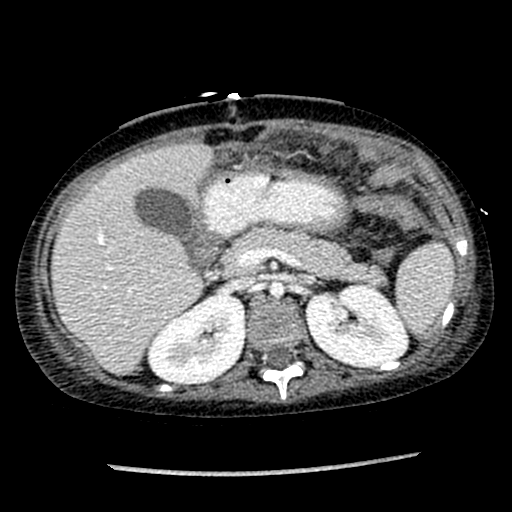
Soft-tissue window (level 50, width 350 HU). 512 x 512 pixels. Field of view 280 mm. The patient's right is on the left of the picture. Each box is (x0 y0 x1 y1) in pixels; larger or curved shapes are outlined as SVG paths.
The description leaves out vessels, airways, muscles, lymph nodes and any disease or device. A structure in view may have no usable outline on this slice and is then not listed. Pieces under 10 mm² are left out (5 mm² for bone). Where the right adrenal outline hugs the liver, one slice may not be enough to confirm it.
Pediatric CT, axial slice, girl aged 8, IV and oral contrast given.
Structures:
- Spinal canal: (265 342 291 368)
- Liver: outline M188 142L205 143L213 150V161L198 184V208L196 210L181 192L172 187L144 185L133 192L132 209L141 226L174 238L183 245L191 265L202 278L203 291L193 303L169 318L152 334L132 371L124 375L111 373L66 328L57 311L50 275L56 237L72 209L106 171L153 150Z; 66.5 cm²
- Gallbladder: (134 188 194 239); 6.8 cm²
- Spleen: outline M435 241L443 242L449 249L453 263V281L447 299L431 327L427 332L414 333L407 327L398 309L395 293L396 277L401 263L411 252Z; 12.1 cm²
- Stomach: outline M242 166L300 170L332 182L341 189L347 202L345 223L327 233L275 224H254L227 239L213 237L201 219L202 187L213 174Z; 25.4 cm²
- Pancreas: outline M258 226H274L338 242L347 249L354 262L378 266L385 273L387 283L381 287L321 277L293 255L271 247L252 248L239 257L243 268L251 269L261 265V271L248 275L219 276L215 269L216 261L240 234Z; 14.6 cm²
- Duodenum: (188 235 220 266); 2.4 cm²
- Right kidney: outline M220 294L238 299L244 310V341L233 365L221 375L201 384L175 383L156 375L147 358L148 347L154 337L180 314Z; 19.4 cm²
- Left kidney: outline M355 285L374 287L397 314L408 340L407 349L399 357L371 367L351 365L328 354L312 337L306 313L310 298L326 292L340 294Z; 18.9 cm²
- Bones: outline M294 364L298 365L301 368L302 373L301 375L292 376L287 381L285 388V397L282 398L278 385L274 381L265 380L263 377L264 372L268 369L283 371Z; (381 361 398 369); (442 303 453 323); (456 240 466 254)
- Skin surface: outline M255 94L328 98L372 112L411 133L447 164L477 208L489 247L493 312L482 343L457 372L439 383L392 400L332 411L244 419H192L110 409L67 395L48 379L30 355L16 316L18 260L38 209L65 171L92 145L122 124L172 106Z